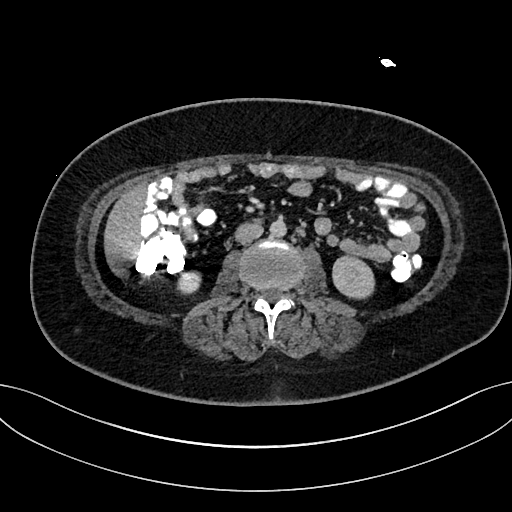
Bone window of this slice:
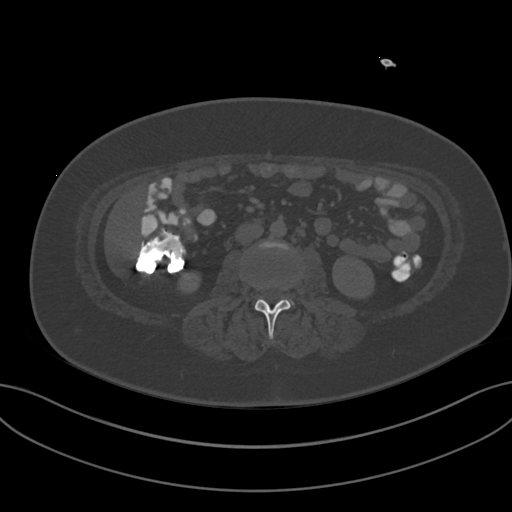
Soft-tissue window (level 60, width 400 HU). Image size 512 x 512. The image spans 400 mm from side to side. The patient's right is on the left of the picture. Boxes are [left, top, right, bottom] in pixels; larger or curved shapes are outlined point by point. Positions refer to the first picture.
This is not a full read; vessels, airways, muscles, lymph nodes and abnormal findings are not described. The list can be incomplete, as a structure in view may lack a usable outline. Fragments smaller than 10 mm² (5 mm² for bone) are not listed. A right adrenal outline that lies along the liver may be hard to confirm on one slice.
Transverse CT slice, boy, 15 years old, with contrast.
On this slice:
Liver at outline 141,182 145,182 147,188 139,219 139,245 132,268 124,281 118,278 108,265 103,245 104,232 115,203. Small intestine at outline 222,163 230,165 231,169 228,173 185,183 184,199 192,207 195,204 203,203 216,214 215,221 207,226 202,226 195,219 192,220 198,235 195,241 185,241 177,226 165,223 158,225 141,239 141,215 148,185 151,182 166,177 174,178 177,173 182,171 191,172 201,167; outline 263,161 279,164 315,165 325,168 326,171 319,178 309,179 307,181 311,186 310,192 307,195 300,196 291,194 287,190 287,188 291,184 300,179 299,177 290,178 282,172 276,172 268,177 263,177 251,172 248,168 248,164 259,164; outline 335,167 393,180 412,191 419,202 424,202 425,211 421,216 425,224 423,229 416,233 420,237 418,248 412,252 404,249 391,251 389,260 379,262 346,253 338,245 330,246 325,236 317,234 314,220 326,217 332,224 329,233 342,240 352,239 364,245 384,245 391,237 399,237 388,229 387,220 374,201 374,197 382,195 372,186 359,191 352,184 337,179 with a hole 393,207 403,209 412,207 416,214 407,220 396,220 388,212. The large intestine is at [135, 225, 186, 274]; [390, 250, 422, 282]. Right kidney at [177, 271, 201, 295]. Left kidney: [332, 256, 374, 298]. Bones: outline 260,298 264,300 271,309 281,299 290,300 293,303 289,308 283,309 277,315 273,325 273,336 271,338 268,335 268,323 265,315 261,311 254,308 255,303; [260, 242, 287, 249]. Skin surface at outline 230,98 314,100 378,110 420,124 464,151 487,180 510,241 510,300 493,330 476,345 404,381 362,395 310,405 228,407 176,401 118,385 67,361 42,332 30,294 34,236 57,179 87,146 124,124 179,106.